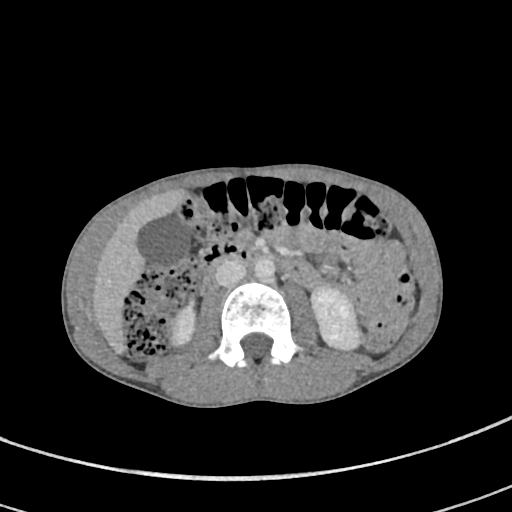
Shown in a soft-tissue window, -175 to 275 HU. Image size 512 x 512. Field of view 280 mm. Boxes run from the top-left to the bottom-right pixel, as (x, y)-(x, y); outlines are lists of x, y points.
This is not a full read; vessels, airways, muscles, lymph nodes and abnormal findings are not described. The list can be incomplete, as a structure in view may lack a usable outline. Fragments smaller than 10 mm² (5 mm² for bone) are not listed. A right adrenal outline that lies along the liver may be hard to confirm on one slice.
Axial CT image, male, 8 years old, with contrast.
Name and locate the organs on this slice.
[{"structure": "liver", "location": ["outline (177, 188) (184, 190) (174, 208) (167, 214) (146, 219) (135, 232) (134, 245) (141, 264) (121, 301) (121, 353) (117, 354) (103, 336) (93, 311) (93, 284) (98, 258) (114, 228) (134, 205) (149, 196)"]},
{"structure": "large intestine", "location": ["outline (191, 254) (195, 254) (197, 259) (198, 286) (194, 295) (179, 308) (171, 322) (169, 350) (143, 362) (130, 361) (123, 350) (121, 310) (123, 299) (135, 282) (142, 264) (161, 269) (172, 268)", "outline (243, 174) (272, 175) (298, 181) (323, 180) (356, 188) (383, 211) (391, 222) (391, 230) (384, 239) (368, 241) (340, 231) (290, 226) (259, 230) (250, 243) (232, 238) (197, 243) (186, 223) (174, 214) (181, 198) (188, 190)", "(363, 333)-(398, 352)"]},
{"structure": "gallbladder", "location": ["(136, 216)-(191, 267)"]},
{"structure": "right kidney", "location": ["(170, 305)-(195, 347)"]},
{"structure": "duodenum", "location": ["outline (228, 240) (251, 245) (257, 248) (260, 251) (260, 254) (253, 264) (253, 269) (250, 273) (237, 259) (226, 259) (219, 263) (215, 269) (215, 277) (218, 285) (213, 291) (203, 294) (201, 289) (202, 275) (199, 265) (200, 253) (205, 246) (211, 242)"]},
{"structure": "small intestine", "location": ["outline (300, 227) (338, 232) (363, 242) (397, 239) (403, 244) (415, 282) (416, 301) (401, 334) (362, 332) (354, 304) (333, 284) (306, 290) (281, 276) (278, 258) (287, 257) (305, 260) (339, 283) (350, 283) (357, 278) (341, 259) (333, 255) (281, 246) (261, 236) (266, 231)"]},
{"structure": "left kidney", "location": ["(311, 286)-(359, 349)"]},
{"structure": "bones", "location": ["outline (249, 283) (258, 283) (273, 289) (285, 303) (289, 314) (291, 338) (296, 346) (286, 362) (275, 363) (272, 360) (273, 340) (260, 331) (247, 333) (240, 340) (243, 365) (230, 366) (218, 356) (212, 355) (222, 340) (224, 303) (236, 288)"]},
{"structure": "skin surface", "location": ["outline (282, 164) (323, 166) (380, 182) (400, 192) (421, 213) (439, 255) (443, 295) (435, 330) (412, 359) (350, 393) (318, 403) (296, 405) (261, 400) (225, 407) (191, 407) (111, 379) (91, 367) (78, 354) (64, 325) (62, 278) (78, 235) (99, 210) (131, 190) (173, 174) (206, 168) (253, 171)"]}]